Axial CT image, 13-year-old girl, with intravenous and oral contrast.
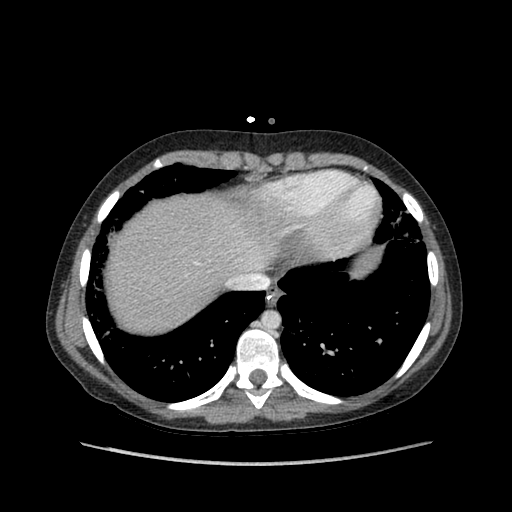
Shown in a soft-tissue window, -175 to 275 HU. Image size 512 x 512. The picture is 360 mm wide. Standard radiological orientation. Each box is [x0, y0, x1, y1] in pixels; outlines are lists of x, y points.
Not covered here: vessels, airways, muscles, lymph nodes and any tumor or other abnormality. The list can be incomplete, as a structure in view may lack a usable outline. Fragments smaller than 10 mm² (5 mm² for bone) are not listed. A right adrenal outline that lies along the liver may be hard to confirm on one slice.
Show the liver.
Outline 184,194 225,195 243,202 277,231 285,251 267,269 228,276 214,299 168,331 157,335 124,331 113,319 105,289 106,264 112,241 121,227 145,205; outline 377,245 384,246 381,258 377,266 369,274 353,280 349,274 349,269 352,264 362,253 369,248.
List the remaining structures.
Right lung: outline 177,163 230,170 234,175 201,191 180,191 152,197 118,228 113,226 106,233 106,253 98,273 101,280 98,289 113,324 127,334 151,338 182,326 230,292 263,292 264,306 240,333 233,357 216,383 187,399 160,401 129,386 107,361 86,308 86,289 96,238 116,203 144,177
Heart: outline 325,167 350,170 368,178 379,195 381,211 374,235 364,248 335,259 310,261 297,253 292,237 256,212 246,197 254,184 267,178
Spinal canal: outline 255,370 262,370 266,374 266,380 261,384 254,384 249,380 250,373
Esophagus: [265, 288, 277, 305]
Left lung: outline 376,181 390,188 403,205 395,219 389,222 391,227 398,227 407,215 415,221 417,230 414,229 413,233 406,230 397,239 408,239 412,244 421,242 425,246 429,281 427,314 405,357 387,379 356,395 334,395 302,380 284,355 280,339 285,326 278,301 286,292 278,283 291,270 316,268 336,261 344,262 341,271 349,282 362,282 380,269 390,240 375,239 384,218 383,198 with a hole 378,337 383,340 379,346 374,341 with a hole 322,341 328,348 338,349 335,356 321,354 319,344
Bones: outline 85,250 89,252 90,259 87,279 82,284 79,280 79,269 81,257; outline 85,318 89,322 101,350 102,361 100,361 92,351 85,337 82,323 82,321; outline 114,192 118,193 117,200 105,217 99,221 97,216 100,208; outline 255,329 268,333 275,342 278,358 276,376 281,381 278,386 262,387 267,379 267,374 263,369 256,368 248,376 253,387 249,389 238,387 236,383 240,375 236,371 233,378 216,399 188,410 177,410 170,407 172,404 203,394 212,388 231,366 236,368 238,363 237,348 240,338 244,333; outline 268,391 269,394 260,408 257,408 252,403 246,393 248,392 252,395 260,396; outline 284,364 305,385 318,392 336,398 339,401 334,404 328,404 317,402 300,395 282,376 281,367; outline 426,324 429,324 430,328 420,352 410,366 399,376 397,374 398,372 403,366 408,354; outline 405,194 411,196 419,206 423,216 421,220 415,218 408,210 403,200; outline 430,252 433,253 435,256 438,265 438,280 435,284 433,284 430,281 428,274 428,255
Skin surface: outline 183,130 344,132 377,145 414,177 434,203 449,232 459,267 462,297 461,322 453,346 438,371 417,393 389,409 336,425 282,431 206,433 168,429 148,423 96,399 82,387 55,355 46,331 48,298 64,240 88,196 116,164 143,144